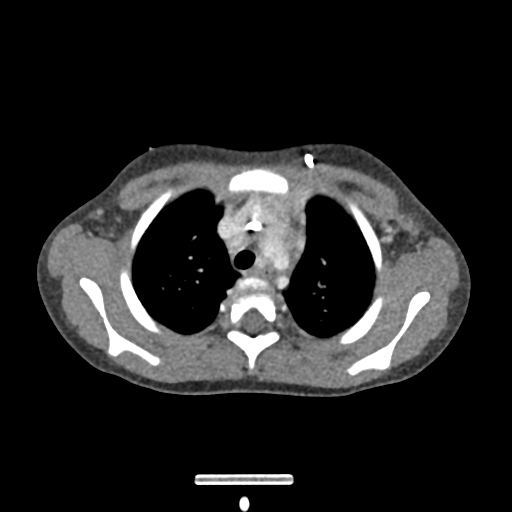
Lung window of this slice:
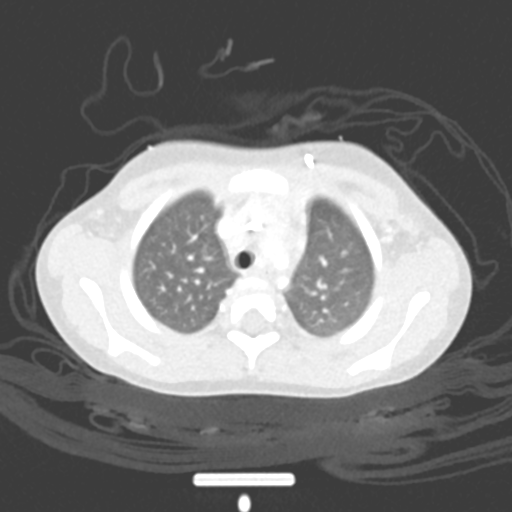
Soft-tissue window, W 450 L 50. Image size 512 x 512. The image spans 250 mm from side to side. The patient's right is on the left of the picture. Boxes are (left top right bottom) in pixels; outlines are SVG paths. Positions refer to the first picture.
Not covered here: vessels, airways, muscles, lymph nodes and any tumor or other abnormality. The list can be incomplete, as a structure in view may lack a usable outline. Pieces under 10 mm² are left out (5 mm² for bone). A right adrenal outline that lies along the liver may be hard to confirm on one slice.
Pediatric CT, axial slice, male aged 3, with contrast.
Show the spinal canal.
Outline M253 308L257 310L265 319V326L256 333L246 331L242 328L240 324V319L242 315Z.
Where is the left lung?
Outline M316 198H326L348 216L361 234L373 264L371 294L361 314L346 327L323 336L311 333L295 319L285 296L306 249L308 208Z; 19.3 cm².
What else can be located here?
Right lung: outline M195 188L208 189L222 204L223 213L217 223V233L241 272L227 291L213 322L199 332L181 334L160 324L147 312L134 289L131 264L141 237L158 213L169 202Z; 26.3 cm²
Esophagus: (247 263 275 280)
Bones: outline M83 278L91 280L99 288L103 299L105 319L111 327L120 336L156 357L158 360L156 364L150 363L141 356L129 350H124L115 355L110 353V342L105 319L96 308L90 297L82 288L80 281Z; outline M124 273L127 275L140 304L153 322L155 330H150L142 325L135 318L128 307L122 292L120 282L121 276Z; outline M166 193H168L169 196L147 225L137 241L133 243L132 236L142 215L157 199Z; outline M231 332H238L253 338L272 332L277 335V338L274 342L265 347L257 354L251 365L248 360L247 354L230 339L229 334Z; outline M251 170H265L282 177L287 183L286 191L283 193L257 191L251 189L234 191L230 188V182L235 176Z; outline M254 295H264L271 300L275 308V317L272 320H269L257 308L251 307L247 309L236 321H233L231 318L232 306L241 298Z; (240 278 262 286); outline M377 300L381 301V306L375 320L369 329L356 340L349 343L343 342V336L364 316L370 307Z; outline M420 292H426L429 298L419 309L397 339L391 353L389 364L383 369L369 368L363 369L353 374L351 373L349 369L355 363L385 347L399 334L405 322L410 301L416 294Z; outline M353 207H355L361 213L377 239L381 254V262L379 265H377L370 247L354 215L352 210Z
Skin surface: outline M176 142L247 150L335 142L361 148L386 164L443 225L467 265V307L447 346L426 367L410 377L333 397L261 392L215 395L165 393L137 385L89 363L70 346L48 314L38 285L40 253L50 233L71 212L103 190L127 164L151 148Z